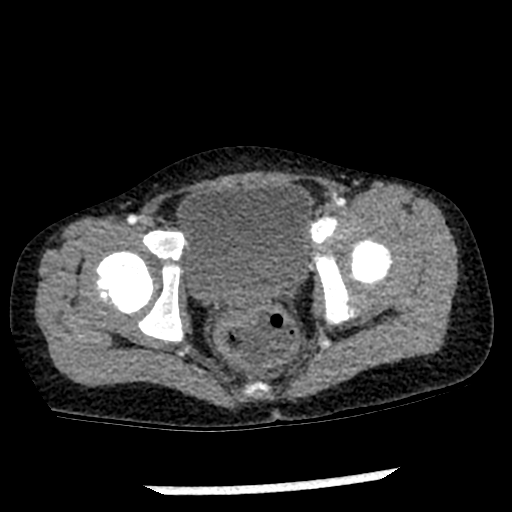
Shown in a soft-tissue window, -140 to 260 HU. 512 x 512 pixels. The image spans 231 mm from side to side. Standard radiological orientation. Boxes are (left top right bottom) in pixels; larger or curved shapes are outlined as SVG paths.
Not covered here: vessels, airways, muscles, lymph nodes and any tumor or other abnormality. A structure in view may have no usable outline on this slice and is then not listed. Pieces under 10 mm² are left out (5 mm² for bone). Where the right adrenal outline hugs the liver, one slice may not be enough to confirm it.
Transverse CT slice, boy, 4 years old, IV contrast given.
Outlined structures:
Right femoral head: outline M117 252H128L138 257L143 262L152 283L148 299L138 309L131 312H122L108 303L101 296L96 285V273L99 264L106 257Z
Urinary bladder: outline M269 185L298 186L307 196L309 264L303 278L293 288L278 293L237 299H208L192 295L187 284L186 237L178 218L182 202L193 194L214 188Z
Rectum: outline M261 303H277L286 307L299 327L302 340L297 354L285 367L269 375L256 376L243 373L227 362L216 351L212 334L216 320L223 310L236 305Z
Left femoral head: outline M362 241L377 242L384 246L389 252V269L385 276L379 281L372 283L362 282L353 275L351 263L352 250L358 243Z
Other bones: outline M172 265L177 266L180 270L177 295L182 336L176 341L164 340L148 335L144 333L138 325L150 312L161 295L163 290V268Z; outline M158 230L180 232L182 234L184 244L181 249V253L177 259H173L171 257H159L152 252L143 242L144 236L150 232Z; (247 383 266 392); (311 218 336 243); outline M317 256L333 258L347 291L348 299L346 305L349 309L353 310V315L337 323L330 321L326 317L324 288L316 267L315 258Z
Skin surface: outline M232 146H261L298 152L341 166L410 180L450 200L473 233L491 295L493 334L488 353L477 370L453 385L398 401L306 421L271 423L246 429L147 425L73 415L51 405L24 362L10 321L12 279L25 247L38 233L58 220L111 198L178 160Z